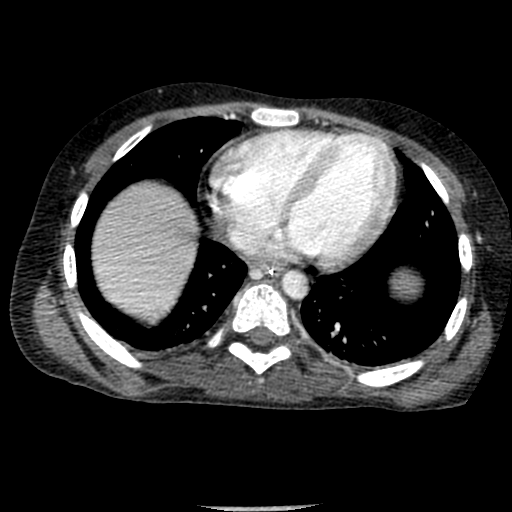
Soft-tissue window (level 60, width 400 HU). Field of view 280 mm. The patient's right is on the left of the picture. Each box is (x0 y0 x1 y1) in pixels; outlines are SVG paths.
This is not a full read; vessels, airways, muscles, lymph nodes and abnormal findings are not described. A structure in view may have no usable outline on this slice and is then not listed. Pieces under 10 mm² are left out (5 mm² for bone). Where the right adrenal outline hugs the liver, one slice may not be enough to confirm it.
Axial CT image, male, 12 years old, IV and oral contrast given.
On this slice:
[{"structure": "spinal canal", "location": ["(251 327 272 345)"]},
{"structure": "right lung", "location": ["outline M198 117L234 120L241 127L201 166L193 202L162 176L132 181L106 201L95 220L89 241L92 279L99 295L111 308L126 317L133 326L149 330L161 325L178 305L203 240L223 245L245 265L246 271L227 305L198 337L167 347L142 349L109 332L84 302L78 285L76 232L92 192L117 161L152 132L179 120Z"], "area": "about 41.6 cm² on this slice"},
{"structure": "left lung", "location": ["outline M400 156L423 172L453 222L460 267L459 290L443 329L426 348L388 363L363 365L341 358L321 346L306 329L300 308L320 276L337 274L355 263L388 227L406 193L404 165Z with a hole M400 261L412 263L427 280L425 296L413 305L398 304L385 291V276Z with a hole M336 321L341 327L339 333L332 337L330 332Z"], "area": "about 50.4 cm² on this slice"},
{"structure": "heart", "location": ["outline M277 127L364 132L384 140L395 155L399 193L393 213L373 243L342 269L319 271L247 263L208 227L200 195L201 176L208 161L225 144L242 134Z"], "area": "about 71.0 cm² on this slice"},
{"structure": "esophagus", "location": ["(266 268 275 276)"]},
{"structure": "liver", "location": ["outline M145 180L163 182L177 190L191 207L197 225L196 251L187 279L170 312L156 324L144 323L109 303L100 290L92 262V244L101 213L123 190Z", "(390 267 421 298)"], "area": "about 37.2 cm² on this slice"},
{"structure": "skeleton", "location": ["(63 245 75 287)", "(71 194 87 226)", "outline M80 313L93 321L112 339L119 343L139 365L137 367H131L118 361L106 353L89 336L85 330L79 316Z", "outline M147 126H149L148 132L123 155L114 159L116 152L122 145L132 136L142 131Z", "(209 331 221 346)", "outline M233 343L242 344L252 353L261 354H268L276 348L282 346L288 349L289 355L286 358L280 359L271 364L262 372L258 373L249 364L236 355H234L229 350L230 346Z", "(232 284 289 335)", "(252 108 297 125)", "outline M417 361L420 362V365L414 372L402 379L387 385L371 386L362 383L359 380L360 376L369 372Z", "outline M422 164L427 166L437 176L445 188L448 196L446 202L430 182L424 171Z", "outline M462 299L466 301V308L463 315V319L454 335L450 339H448L446 333V326L456 305Z", "(458 235 472 269)"]},
{"structure": "outer skin contour", "location": ["outline M180 82L227 84L295 98L360 97L393 102L438 121L472 149L491 175L510 213L511 271L510 298L493 350L477 383L463 402L449 408L426 411L369 407L292 410L145 403L111 397L63 381L39 370L24 356L10 322L12 277L20 244L50 166L70 138L102 111L144 90Z"]}]